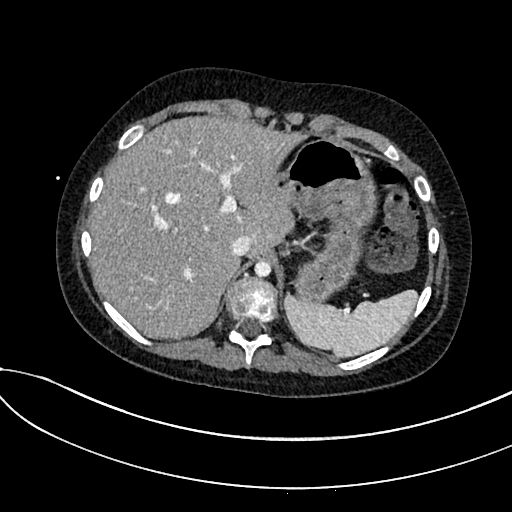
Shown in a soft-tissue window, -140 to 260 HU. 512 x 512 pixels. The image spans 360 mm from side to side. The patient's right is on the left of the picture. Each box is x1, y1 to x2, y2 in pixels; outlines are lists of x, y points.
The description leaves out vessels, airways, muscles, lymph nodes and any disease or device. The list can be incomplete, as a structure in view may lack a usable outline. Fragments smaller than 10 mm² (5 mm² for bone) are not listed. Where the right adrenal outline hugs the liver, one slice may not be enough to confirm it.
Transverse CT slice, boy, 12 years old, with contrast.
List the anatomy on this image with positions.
[{"structure": "liver", "location": ["outline [194, 116, 238, 118, 267, 130, 308, 134, 284, 156, 271, 179, 273, 191, 293, 214, 294, 224, 279, 244, 250, 258, 246, 254, 254, 239, 248, 234, 235, 238, 230, 248, 239, 257, 240, 265, 225, 280, 210, 321, 189, 337, 152, 339, 143, 335, 103, 297, 94, 283, 88, 261, 92, 252, 90, 210, 102, 192, 105, 168, 115, 156, 161, 124]"]},
{"structure": "spinal canal", "location": ["x1=242 y1=318 x2=260 y2=337"]},
{"structure": "stomach", "location": ["outline [319, 139, 339, 144, 362, 160, 378, 190, 381, 215, 361, 245, 352, 279, 325, 301, 310, 302, 296, 294, 294, 277, 300, 264, 322, 250, 330, 233, 330, 221, 326, 217, 312, 221, 297, 209, 288, 208, 272, 181, 305, 143]"]},
{"structure": "spleen", "location": ["outline [409, 289, 416, 291, 417, 299, 401, 327, 382, 345, 348, 357, 338, 357, 329, 349, 301, 341, 284, 308, 285, 297, 292, 294, 307, 303, 331, 305, 350, 312, 363, 301, 377, 302]"]},
{"structure": "large intestine", "location": ["outline [389, 165, 402, 172, 403, 182, 419, 205, 418, 254, 417, 263, 411, 270, 382, 275, 370, 271, 365, 266, 362, 248, 366, 239, 382, 222, 384, 198, 376, 176, 381, 169]"]},
{"structure": "bones", "location": ["x1=82 y1=232 x2=91 y2=254", "x1=90 y1=178 x2=102 y2=200", "outline [105, 303, 109, 304, 145, 340, 145, 342, 138, 341, 115, 322, 106, 310, 104, 306]", "x1=120 y1=126 x2=141 y2=147", "outline [233, 331, 238, 333, 249, 342, 255, 340, 259, 336, 264, 334, 270, 339, 270, 342, 259, 345, 253, 351, 250, 361, 248, 362, 246, 360, 245, 349, 240, 344, 233, 341, 230, 338, 230, 334]", "outline [260, 290, 263, 291, 265, 296, 269, 299, 267, 302, 260, 305, 257, 309, 261, 314, 265, 314, 269, 311, 270, 317, 266, 320, 262, 320, 258, 316, 248, 313, 250, 306, 253, 302, 253, 298, 251, 295, 255, 291]", "outline [381, 348, 385, 348, 386, 351, 380, 357, 369, 363, 354, 369, 345, 369, 341, 366, 344, 363, 359, 358]", "x1=385 y1=147 x2=398 y2=159", "x1=414 y1=177 x2=429 y2=199", "outline [425, 288, 429, 288, 430, 290, 429, 298, 423, 308, 418, 313, 416, 313, 418, 300]", "x1=428 y1=229 x2=439 y2=251"]},
{"structure": "skin surface", "location": ["outline [211, 66, 243, 70, 288, 82, 323, 82, 370, 90, 406, 107, 434, 136, 453, 172, 467, 210, 471, 231, 471, 267, 455, 333, 442, 356, 425, 372, 400, 385, 377, 391, 323, 399, 279, 399, 182, 383, 150, 373, 114, 355, 77, 322, 62, 293, 56, 265, 56, 224, 68, 176, 104, 124, 139, 90, 172, 72]"]}]